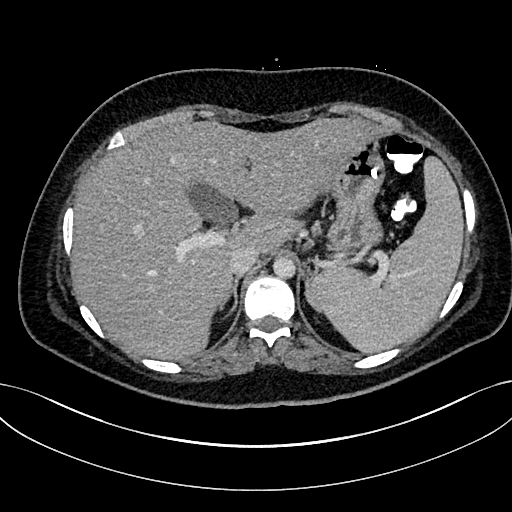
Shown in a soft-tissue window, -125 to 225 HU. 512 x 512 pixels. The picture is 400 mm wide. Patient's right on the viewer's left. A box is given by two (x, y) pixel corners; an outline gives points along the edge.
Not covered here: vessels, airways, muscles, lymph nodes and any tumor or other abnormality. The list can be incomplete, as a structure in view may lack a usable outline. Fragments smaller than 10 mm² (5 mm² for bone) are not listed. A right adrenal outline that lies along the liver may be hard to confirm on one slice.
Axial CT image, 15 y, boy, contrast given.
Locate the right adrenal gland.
Outline (237, 275) (243, 276) (238, 279) (236, 286) (237, 304) (233, 312) (223, 320) (223, 317) (233, 305) (233, 296) (231, 295) (229, 297) (221, 310) (219, 310) (219, 306) (233, 284) (235, 277); 2.1 cm².
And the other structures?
Spinal canal: outline (264, 316) (273, 316) (276, 319) (277, 325) (273, 330) (266, 331) (260, 328) (259, 321)
Liver: outline (326, 118) (366, 120) (385, 126) (391, 132) (368, 139) (348, 151) (334, 166) (322, 199) (310, 209) (294, 214) (304, 225) (279, 248) (265, 252) (251, 267) (234, 275) (211, 316) (207, 340) (201, 351) (180, 359) (144, 355) (119, 342) (103, 327) (86, 302) (78, 282) (73, 230) (82, 190) (104, 158) (136, 138) (189, 122) (212, 121) (250, 132) (270, 133) with a hole (189, 178) (204, 179) (228, 194) (239, 208) (238, 220) (226, 226) (207, 222) (195, 214) (182, 194) (184, 183); 254.3 cm²
Gallbladder: outline (194, 179) (210, 184) (227, 195) (233, 201) (238, 211) (237, 218) (233, 223) (224, 224) (205, 219) (189, 205) (186, 201) (184, 190) (186, 183) (189, 180); 10.0 cm²
Spleen: outline (428, 156) (443, 164) (459, 198) (463, 235) (457, 270) (441, 307) (425, 327) (395, 345) (364, 353) (329, 320) (312, 291) (311, 281) (328, 268) (348, 267) (379, 285) (384, 282) (394, 250) (412, 234) (426, 209) (424, 161); 81.7 cm²
Stomach: outline (376, 140) (385, 172) (373, 201) (373, 210) (381, 224) (383, 236) (374, 245) (349, 249) (335, 248) (328, 240) (328, 232) (337, 213) (337, 204) (331, 191) (334, 170) (355, 148); 28.5 cm²
Large intestine: outline (393, 134) (398, 134) (405, 139) (419, 142) (422, 144) (424, 148) (422, 155) (413, 164) (412, 170) (409, 173) (398, 172) (394, 167) (394, 161) (388, 158) (385, 153) (386, 140) (389, 136); outline (403, 190) (410, 191) (413, 194) (416, 202) (416, 209) (412, 212) (404, 212) (401, 219) (396, 221) (392, 218) (390, 213) (399, 192); 9.8 cm²
Left adrenal gland: outline (306, 280) (308, 281) (310, 291) (321, 310) (320, 312) (315, 310) (310, 305) (305, 296) (304, 291); 1.3 cm²
Bones: outline (68, 209) (71, 209) (73, 213) (72, 239) (68, 252) (66, 250) (63, 237) (64, 216); outline (81, 306) (86, 307) (94, 317) (102, 333) (102, 336) (95, 332) (84, 319) (80, 310); (109, 133)-(124, 147); outline (144, 360) (171, 362) (174, 363) (179, 368) (179, 370) (174, 373) (155, 370) (148, 367) (143, 362); outline (260, 278) (278, 279) (285, 283) (290, 289) (293, 296) (293, 312) (288, 319) (284, 320) (271, 313) (252, 319) (247, 314) (245, 308) (246, 292) (249, 286); outline (284, 327) (287, 327) (289, 329) (290, 334) (288, 336) (280, 335) (274, 340) (270, 346) (264, 338) (259, 336) (250, 336) (250, 330) (252, 328) (258, 329) (266, 333) (272, 333); outline (390, 350) (398, 351) (393, 357) (387, 361) (371, 367) (356, 366) (357, 362) (369, 356); outline (458, 282) (460, 282) (462, 286) (461, 292) (454, 304) (441, 316) (440, 315) (450, 292); outline (466, 190) (471, 196) (474, 208) (474, 221) (470, 230) (468, 229) (466, 221) (466, 212) (464, 204) (464, 192)
Skin surface: outline (324, 66) (377, 70) (414, 84) (455, 117) (479, 150) (495, 181) (511, 226) (511, 311) (493, 335) (406, 379) (365, 395) (321, 405) (245, 409) (195, 407) (138, 393) (61, 359) (31, 337) (22, 321) (18, 303) (18, 274) (26, 232) (42, 190) (64, 148) (102, 103) (141, 80) (167, 72) (198, 68) (291, 71)